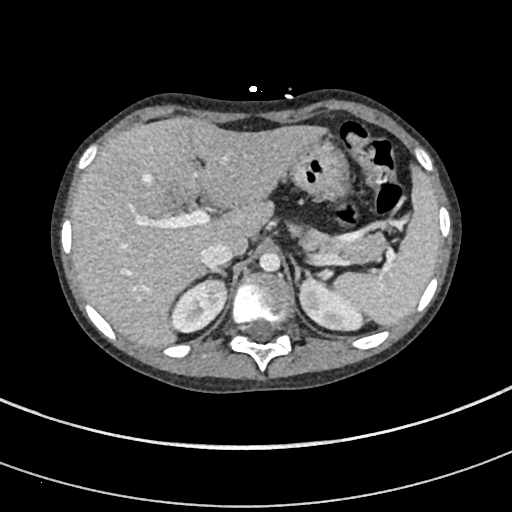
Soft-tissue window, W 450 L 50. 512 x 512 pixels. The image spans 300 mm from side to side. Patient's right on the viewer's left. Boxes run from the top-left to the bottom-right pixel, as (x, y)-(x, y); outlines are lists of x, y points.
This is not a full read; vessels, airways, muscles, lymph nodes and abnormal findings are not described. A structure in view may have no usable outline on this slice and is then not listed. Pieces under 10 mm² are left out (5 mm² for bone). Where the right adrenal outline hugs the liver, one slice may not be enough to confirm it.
Axial CT image, female aged 10, contrast given.
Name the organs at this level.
Vertebral canal, liver, spleen, stomach, pancreas, small bowel, large bowel, right adrenal, left adrenal, right kidney and left kidney.
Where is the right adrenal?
At (209, 269)-(226, 277).
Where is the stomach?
Outline (319, 141) (327, 141) (336, 145) (346, 157) (350, 172) (351, 192) (344, 201) (332, 202) (315, 197) (300, 188) (289, 176) (290, 166) (295, 158) (305, 148); area 9.9 cm².
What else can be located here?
- Vertebral canal: outline (256, 323) (266, 323) (271, 327) (272, 334) (268, 339) (264, 341) (258, 341) (250, 336) (250, 328)
- Liver: outline (173, 118) (196, 119) (229, 131) (264, 131) (292, 125) (322, 126) (327, 130) (288, 164) (267, 197) (273, 203) (273, 215) (248, 239) (243, 253) (233, 255) (230, 248) (222, 243) (210, 245) (199, 252) (198, 257) (207, 270) (176, 296) (169, 309) (168, 322) (177, 339) (169, 345) (145, 346) (118, 332) (84, 295) (70, 255) (73, 238) (70, 214) (82, 177) (108, 142) (140, 124); area 113.9 cm²
- Spleen: outline (412, 162) (426, 175) (435, 195) (439, 220) (435, 264) (413, 311) (397, 323) (379, 325) (339, 296) (332, 284) (346, 272) (382, 276) (393, 265) (414, 210); area 23.5 cm²
- Pancreas: outline (287, 219) (317, 230) (329, 238) (341, 242) (351, 242) (368, 234) (377, 234) (384, 244) (384, 249) (376, 259) (357, 264) (350, 262) (339, 254) (306, 251) (299, 245) (299, 241) (296, 238) (292, 239) (285, 222); area 7.0 cm²
- Small bowel: outline (348, 201) (353, 202) (358, 207) (360, 213) (359, 223) (352, 228) (345, 228) (341, 226) (336, 222) (333, 217) (333, 212) (336, 206); area 2.1 cm²
- Large bowel: outline (350, 119) (361, 123) (372, 137) (387, 138) (392, 143) (396, 179) (404, 187) (404, 191) (394, 208) (384, 215) (375, 214) (376, 192) (366, 184) (366, 177) (360, 166) (340, 140) (339, 126) (343, 121); area 10.9 cm²
- Left adrenal: (289, 254)-(300, 282)
- Right kidney: outline (210, 279) (221, 280) (226, 286) (227, 295) (222, 309) (211, 321) (200, 329) (192, 332) (178, 331) (171, 324) (171, 314) (176, 302) (187, 290); area 7.3 cm²
- Left kidney: outline (309, 278) (317, 280) (356, 309) (363, 318) (362, 325) (352, 330) (335, 330) (323, 327) (315, 322) (303, 309) (299, 297) (302, 282); area 7.1 cm²
- Bone: (62, 221)-(71, 252); (79, 147)-(95, 168); outline (87, 305) (93, 308) (107, 322) (113, 332) (114, 338) (107, 336) (90, 319) (86, 311); (164, 345)-(189, 357); outline (285, 335) (289, 339) (290, 349) (286, 354) (272, 357) (262, 370) (250, 354) (246, 352) (236, 351) (231, 346) (232, 340) (237, 336) (244, 337) (249, 342) (265, 345) (268, 343) (275, 343) (279, 337); outline (244, 285) (253, 285) (257, 287) (261, 294) (263, 301) (262, 304) (267, 306) (269, 308) (269, 311) (274, 316) (279, 316) (279, 318) (273, 321) (270, 321) (264, 317) (258, 317) (249, 321) (236, 321) (234, 318) (234, 301) (239, 288); outline (381, 332) (387, 332) (388, 334) (385, 339) (376, 346) (362, 349) (353, 344) (356, 340); (416, 150)-(431, 169); (418, 279)-(436, 310); (439, 208)-(449, 235)
- Body surface (skin): outline (326, 88) (348, 90) (382, 104) (420, 134) (445, 167) (459, 205) (461, 241) (449, 288) (433, 318) (386, 361) (339, 381) (308, 389) (199, 393) (139, 373) (107, 353) (72, 314) (58, 279) (50, 245) (54, 202) (66, 167) (78, 147) (113, 116) (156, 94) (179, 92) (226, 101) (273, 101) (294, 99) (304, 92)